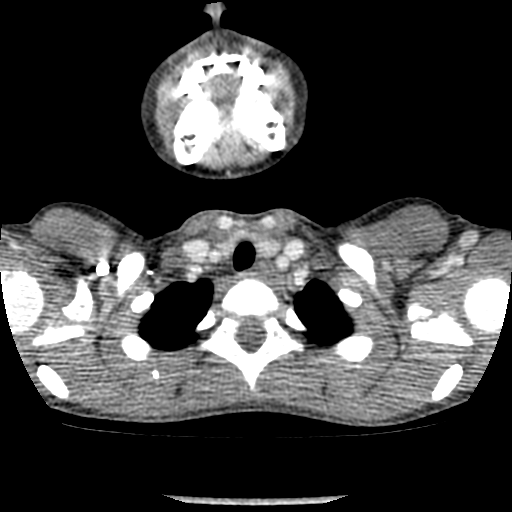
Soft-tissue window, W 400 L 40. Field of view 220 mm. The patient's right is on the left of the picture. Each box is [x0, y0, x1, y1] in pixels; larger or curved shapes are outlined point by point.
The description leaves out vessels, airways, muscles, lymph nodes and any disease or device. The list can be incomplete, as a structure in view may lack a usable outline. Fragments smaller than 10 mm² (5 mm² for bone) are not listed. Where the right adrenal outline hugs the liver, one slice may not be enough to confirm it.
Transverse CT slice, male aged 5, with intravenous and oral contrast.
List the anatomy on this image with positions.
- Vertebral canal: [235, 318, 266, 347]
- Right lung: outline 199,280 209,281 212,292 209,306 195,326 195,338 189,343 173,349 151,345 142,337 140,324 151,309 157,294 175,282 192,284
- Left lung: [294, 280, 351, 344]
- Esophagus: [247, 260, 276, 283]
- Bone: [2, 270, 43, 333]; outline 71,325 82,326 83,334 77,337 67,338 56,344 47,344 47,346 43,344 36,346 33,343 33,340 42,335 44,333 44,330 49,330 52,328 55,329 57,326 61,328 63,326; outline 41,365 51,368 60,377 68,390 68,394 66,397 59,397 51,393 41,382 37,375 38,368; [62, 280, 92, 321]; [117, 253, 143, 290]; [122, 334, 148, 360]; [130, 292, 153, 312]; outline 212,54 245,55 251,65 255,64 263,72 265,83 256,89 283,118 282,148 275,151 263,148 259,139 240,122 237,101 243,76 235,75 240,64 236,60 225,63 226,73 213,76 214,80 208,86 208,96 203,88 200,89 201,97 215,110 210,117 213,126 211,134 193,163 184,164 178,160 174,151 174,130 184,110 196,101 187,93 179,94 180,81 187,70 190,73 192,71 197,61; [198, 310, 215, 330]; outline 225,317 238,323 233,338 249,354 256,352 266,340 268,333 264,326 266,320 270,318 274,318 287,335 300,344 302,348 300,350 292,349 269,361 259,372 254,385 251,386 242,371 234,363 202,347 202,344 212,336; [222, 279, 278, 316]; [285, 308, 304, 330]; [338, 288, 361, 306]; [338, 335, 371, 361]; outline 346,244 361,248 371,256 374,273 374,279 372,283 369,283 343,260 340,249; [407, 305, 431, 321]; [411, 313, 472, 345]; outline 454,364 458,364 461,366 462,375 460,379 447,395 438,400 432,399 431,393 438,383 439,379 443,373; [464, 277, 508, 332]
- Body surface (skin): outline 411,197 429,200 474,222 509,230 511,239 510,307 483,372 462,401 414,421 362,428 276,413 238,413 166,424 133,424 77,417 54,407 39,391 1,307 1,227 24,220 53,204 73,202 92,206 136,230 156,234 207,210 255,212 282,209 318,222 335,223 386,202; outline 214,20 286,54 300,69 307,89 305,122 293,147 266,169 233,179 202,178 173,167 151,146 141,118 143,93 153,72